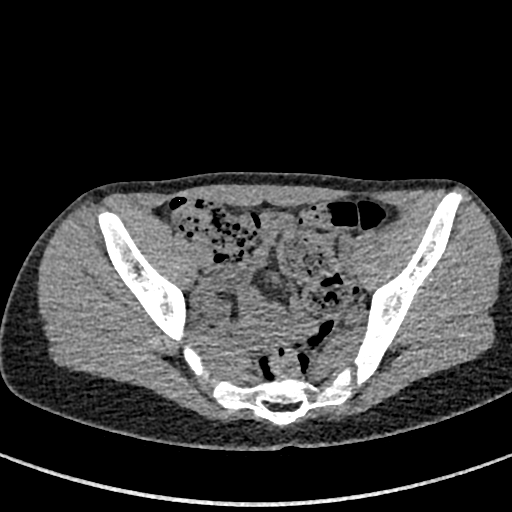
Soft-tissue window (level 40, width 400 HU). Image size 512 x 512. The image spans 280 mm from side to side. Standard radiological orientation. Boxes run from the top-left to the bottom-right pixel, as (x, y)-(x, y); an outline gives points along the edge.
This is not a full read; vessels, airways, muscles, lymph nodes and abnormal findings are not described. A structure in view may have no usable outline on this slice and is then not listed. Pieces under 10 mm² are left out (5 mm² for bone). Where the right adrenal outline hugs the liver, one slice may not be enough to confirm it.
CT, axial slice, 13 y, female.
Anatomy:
Large intestine at outline (174, 195) (194, 196) (255, 209) (261, 219) (263, 238) (249, 260) (233, 271) (206, 273) (203, 269) (205, 247) (179, 233) (167, 221) (166, 202); outline (357, 198) (371, 199) (387, 210) (385, 221) (377, 229) (367, 232) (346, 229) (333, 239) (342, 272) (364, 286) (366, 292) (350, 302) (336, 328) (322, 346) (312, 352) (306, 347) (304, 338) (315, 329) (318, 319) (294, 295) (304, 283) (280, 271) (274, 251) (280, 239) (296, 229) (296, 215) (304, 206). The gonad (ovary) is at (189, 287)-(215, 310). The small intestine is at outline (264, 210) (288, 212) (294, 218) (294, 228) (277, 238) (272, 258) (278, 272) (297, 284) (292, 296) (315, 323) (298, 343) (267, 345) (250, 358) (242, 359) (227, 352) (207, 333) (205, 316) (216, 307) (218, 293) (214, 287) (200, 285) (197, 281) (201, 276) (237, 273) (250, 263) (266, 237) (262, 218). Rectum at (254, 345)-(312, 381). The bones are at outline (104, 212) (113, 213) (119, 218) (146, 261) (182, 293) (185, 317) (179, 339) (169, 336) (151, 318) (114, 267) (99, 223) (99, 215); (184, 347)-(202, 374); outline (345, 370) (349, 371) (349, 382) (346, 388) (350, 393) (341, 403) (311, 407) (302, 416) (285, 424) (275, 423) (259, 416) (251, 408) (225, 407) (214, 396) (214, 390) (221, 382) (244, 389) (272, 382) (295, 380) (316, 389) (325, 390) (330, 388) with a hole (261, 399) (275, 402) (294, 402) (301, 399) (303, 403) (294, 412) (273, 413) (260, 403); outline (453, 192) (461, 198) (445, 248) (417, 288) (377, 366) (365, 380) (358, 383) (355, 359) (367, 331) (372, 297) (408, 265) (437, 207). Skin surface at outline (212, 172) (299, 172) (366, 180) (439, 178) (469, 188) (510, 230) (511, 235) (510, 395) (427, 427) (370, 441) (273, 451) (218, 451) (145, 441) (83, 425) (26, 403) (1, 383) (1, 309) (27, 254) (48, 225) (78, 197) (99, 186) (123, 181) (169, 180).